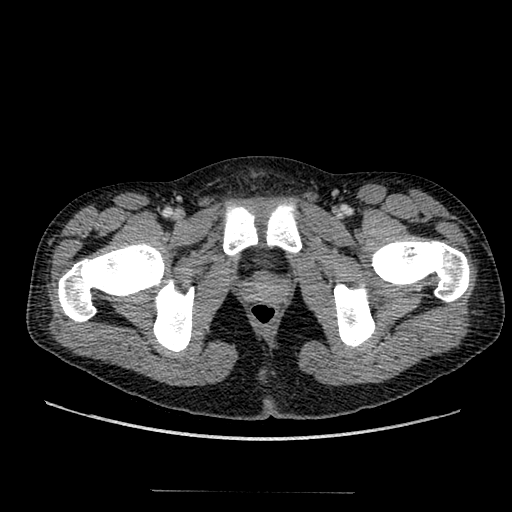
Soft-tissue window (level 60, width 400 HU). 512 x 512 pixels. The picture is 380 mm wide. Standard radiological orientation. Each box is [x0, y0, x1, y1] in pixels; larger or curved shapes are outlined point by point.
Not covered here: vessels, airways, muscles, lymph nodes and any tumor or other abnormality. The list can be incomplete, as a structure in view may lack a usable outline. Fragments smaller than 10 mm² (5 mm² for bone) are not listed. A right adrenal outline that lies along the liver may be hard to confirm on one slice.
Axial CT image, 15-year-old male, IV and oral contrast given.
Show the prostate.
At [240, 275, 289, 303].
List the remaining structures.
- Right proximal femur: outline 137,243 150,244 160,253 164,269 159,281 125,295 109,293 91,286 89,293 96,309 94,315 82,322 72,319 65,312 58,297 60,277 77,262
- Rectum: [248, 302, 278, 333]
- Left proximal femur: outline 428,241 439,242 458,250 467,260 467,287 455,299 444,301 435,295 437,278 434,274 411,283 397,284 382,279 372,267 373,254 384,244
- Other bones: [153, 280, 194, 351]; [223, 207, 257, 255]; [266, 205, 301, 252]; [333, 284, 374, 346]
- Outer skin contour: outline 245,156 288,158 334,174 411,174 425,178 452,194 475,218 497,269 506,307 493,342 456,371 383,407 328,421 237,421 193,415 155,405 65,363 33,340 26,322 26,309 34,259 44,232 65,206 79,196 105,186 126,182 168,182 211,164